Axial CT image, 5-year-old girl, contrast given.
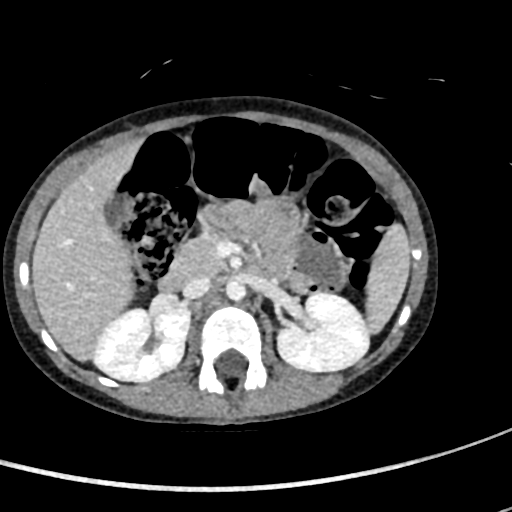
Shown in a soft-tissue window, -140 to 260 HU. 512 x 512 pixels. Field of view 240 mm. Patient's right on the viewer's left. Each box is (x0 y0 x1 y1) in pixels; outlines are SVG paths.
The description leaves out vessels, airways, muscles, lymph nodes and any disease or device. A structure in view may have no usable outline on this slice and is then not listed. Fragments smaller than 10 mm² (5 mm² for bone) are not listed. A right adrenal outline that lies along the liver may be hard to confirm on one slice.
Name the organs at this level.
Vertebral canal, liver, gallbladder, spleen, pancreas, duodenum, small bowel, large bowel, right kidney and left kidney.
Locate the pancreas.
Outline M196 237L208 238L213 242L215 253L227 264L225 272L215 276H200L188 279L179 273L169 270L177 248L186 241Z.
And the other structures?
- Vertebral canal: outline M229 351L239 353L243 356L246 362L243 371L239 375L233 377L222 374L216 364L219 356Z
- Liver: outline M138 137L142 139L131 166L120 176L112 195L102 206L106 227L119 238L125 249L134 280L133 292L127 306L101 330L90 357L80 361L57 342L38 306L33 285L36 241L46 216L66 190L105 154Z
- Gallbladder: outline M118 196L123 197L124 213L112 227H108L104 218V205L108 199Z
- Spleen: outline M398 222L407 238L408 277L391 315L382 328L373 334L368 327L365 313L367 277L383 237Z
- Duodenum: outline M169 273L178 274L182 276L185 279V283L179 291L172 293H164L158 289L157 281Z; (248 266 261 273)
- Small bowel: outline M256 198H286L296 202L300 208L299 228L303 232H321L336 246L347 263L345 284L340 291L297 293L284 278L264 277L262 267L256 262L265 254L256 240H218L198 232L200 212L206 204L235 199L253 203Z
- Large bowel: outline M216 116H237L307 130L323 139L330 154L352 158L363 166L392 207L394 217L373 251L362 289L350 285L347 258L295 199L277 195L220 198L195 186L199 207L189 235L175 247L167 272L156 280L155 286L147 291H136L126 245L113 231L126 213L125 197L115 193L118 184L133 166L148 135L158 130L187 135L199 122Z
- Right kidney: outline M175 307L185 308L191 315L183 355L176 366L144 382L115 379L97 366L93 358L94 351L104 330L113 320L137 308L152 320Z
- Left kidney: outline M319 293L334 294L347 300L357 310L367 329L369 344L365 354L346 368L324 372L307 371L287 363L278 351L276 337L280 330L294 328L311 332L320 327L319 322L306 311L308 298Z
- Bone: (19 263 28 285); (42 330 56 350); (99 377 117 386); outline M225 307H235L246 312L253 318L257 326L260 359L266 375L265 384L262 387L246 389L244 384L249 360L234 347H229L220 352L212 362L216 379L223 388L222 393L210 392L206 388L200 389L199 378L204 361L203 329L211 315Z; (398 306 409 324)
- Body surface (skin): outline M230 96L280 98L331 112L366 131L397 160L421 193L435 231L437 292L429 323L413 349L379 383L347 402L316 413L245 425H176L138 421L96 407L53 382L20 345L1 300V241L39 174L63 149L84 134L151 106Z